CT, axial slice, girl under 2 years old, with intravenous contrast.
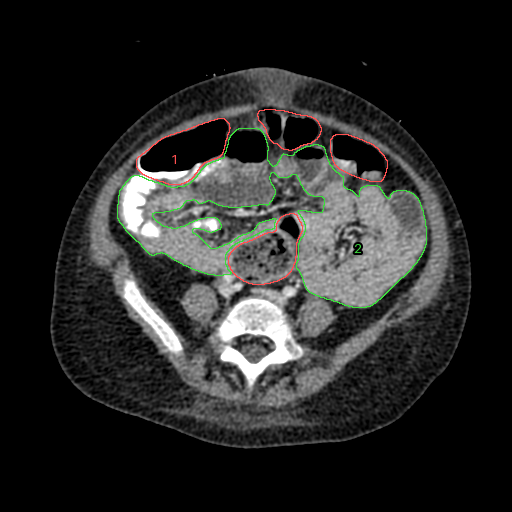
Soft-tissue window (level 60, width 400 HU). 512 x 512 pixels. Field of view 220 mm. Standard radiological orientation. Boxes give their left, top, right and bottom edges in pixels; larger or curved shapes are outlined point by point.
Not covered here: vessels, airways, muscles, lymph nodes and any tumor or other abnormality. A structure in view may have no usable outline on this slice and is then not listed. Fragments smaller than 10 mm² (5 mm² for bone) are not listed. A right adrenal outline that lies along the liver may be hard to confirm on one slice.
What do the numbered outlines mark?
1: large intestine
2: small intestine
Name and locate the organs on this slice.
| Label | Position |
|---|---|
| Small intestine | outline (238, 128) (258, 128) (263, 132) (268, 146) (267, 159) (273, 166) (283, 153) (292, 155) (305, 146) (318, 144) (324, 147) (332, 167) (343, 176) (343, 185) (358, 196) (360, 188) (366, 185) (379, 186) (388, 198) (396, 190) (413, 193) (420, 202) (426, 226) (426, 244) (417, 262) (370, 306) (352, 307) (309, 292) (296, 268) (298, 243) (305, 230) (297, 211) (321, 212) (324, 199) (308, 194) (295, 174) (278, 177) (273, 172) (269, 178) (275, 194) (267, 205) (228, 207) (209, 200) (198, 203) (193, 199) (187, 200) (180, 208) (152, 214) (162, 225) (172, 228) (200, 218) (217, 218) (220, 229) (212, 232) (199, 228) (192, 230) (211, 248) (250, 232) (259, 222) (275, 218) (274, 228) (244, 239) (229, 249) (225, 263) (230, 274) (207, 274) (164, 253) (149, 254) (117, 218) (119, 190) (133, 175) (171, 187) (189, 183) (206, 164) (224, 156) (228, 139) |
| Large intestine | outline (217, 118) (224, 118) (230, 127) (223, 152) (219, 157) (205, 162) (188, 181) (181, 184) (168, 184) (148, 177) (137, 169) (137, 157) (161, 138); outline (289, 213) (296, 214) (302, 225) (302, 231) (296, 243) (295, 262) (291, 271) (277, 281) (264, 284) (248, 283) (237, 277) (228, 264) (230, 252) (243, 242) (274, 231) (279, 218); left=257, top=109, right=321, bottom=150; left=330, top=134, right=387, bottom=181 |
| Skeleton | outline (127, 281) (132, 281) (134, 283) (139, 294) (145, 302) (171, 329) (176, 336) (181, 346) (181, 349) (178, 351) (173, 351) (169, 349) (153, 327) (125, 298) (124, 288); outline (249, 299) (266, 300) (281, 311) (283, 322) (291, 337) (285, 340) (284, 345) (294, 356) (282, 363) (268, 364) (251, 384) (236, 363) (221, 358) (223, 351) (228, 346) (239, 352) (250, 363) (255, 364) (276, 348) (275, 342) (264, 334) (245, 332) (226, 341) (219, 335) (219, 328) (234, 307) |
| Outer skin contour | outline (255, 67) (280, 68) (333, 83) (364, 98) (396, 120) (418, 142) (439, 171) (457, 207) (467, 238) (471, 268) (469, 307) (461, 337) (449, 363) (399, 418) (375, 431) (344, 441) (270, 448) (236, 448) (202, 441) (90, 398) (67, 377) (52, 344) (50, 316) (58, 249) (72, 207) (96, 165) (131, 124) (163, 99) (207, 78) |